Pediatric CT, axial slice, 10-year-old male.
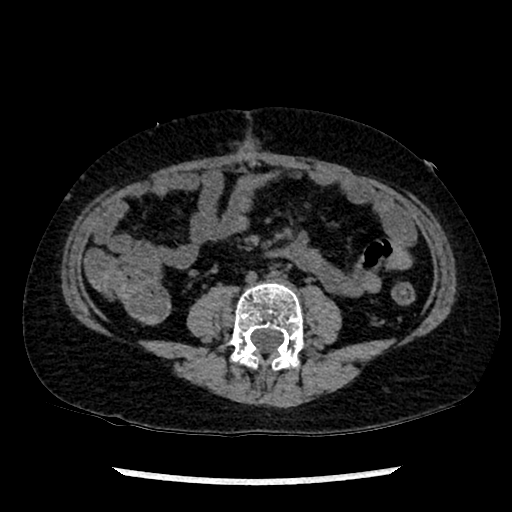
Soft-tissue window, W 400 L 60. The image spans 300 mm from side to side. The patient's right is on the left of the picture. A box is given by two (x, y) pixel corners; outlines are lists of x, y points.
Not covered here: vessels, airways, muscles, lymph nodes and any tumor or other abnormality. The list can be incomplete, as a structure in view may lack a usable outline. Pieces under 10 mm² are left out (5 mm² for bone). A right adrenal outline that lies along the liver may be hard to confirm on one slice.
Structures:
Small intestine at outline (120, 199) (127, 202) (128, 208) (116, 221) (113, 228) (116, 234) (123, 233) (125, 235) (124, 240) (126, 246) (119, 251) (113, 251) (94, 240) (93, 229) (102, 213) (110, 205); outline (211, 169) (220, 170) (224, 177) (216, 202) (218, 218) (228, 207) (237, 178) (245, 174) (273, 169) (317, 169) (358, 178) (391, 198) (409, 216) (416, 232) (416, 241) (409, 250) (414, 261) (406, 269) (383, 267) (379, 272) (382, 285) (377, 292) (345, 297) (329, 292) (315, 274) (285, 257) (264, 257) (264, 252) (285, 246) (304, 229) (309, 242) (321, 251) (325, 259) (347, 273) (364, 246) (386, 234) (380, 219) (368, 204) (355, 204) (336, 184) (317, 184) (305, 172) (300, 178) (280, 176) (257, 188) (252, 194) (249, 224) (244, 229) (201, 242) (195, 259) (186, 268) (167, 265) (157, 246) (175, 248) (189, 241) (190, 216) (198, 209) (202, 186) (193, 190) (170, 189) (163, 198) (153, 192) (139, 196) (130, 195) (130, 192) (159, 175) (200, 173). Large intestine at outline (139, 240) (153, 244) (163, 264) (161, 280) (171, 304) (167, 316) (155, 324) (137, 321) (118, 300) (110, 301) (104, 297) (88, 281) (83, 267) (84, 255) (91, 247) (117, 257); outline (398, 279) (407, 280) (415, 290) (415, 299) (409, 304) (401, 305) (395, 302) (391, 296) (390, 290) (392, 284). The urinary bladder is at (249, 160)-(255, 166). Skeleton: outline (264, 284) (283, 286) (297, 300) (301, 315) (302, 345) (297, 353) (295, 365) (280, 368) (273, 366) (273, 362) (280, 354) (278, 349) (284, 338) (280, 330) (264, 327) (258, 327) (250, 334) (254, 346) (252, 354) (255, 365) (242, 363) (232, 357) (235, 350) (232, 337) (238, 304) (249, 290). Outer skin contour: outline (270, 106) (315, 110) (361, 122) (392, 137) (434, 168) (473, 229) (497, 293) (499, 330) (474, 387) (457, 404) (430, 415) (368, 431) (321, 436) (225, 436) (155, 431) (91, 415) (58, 399) (41, 382) (28, 358) (22, 329) (22, 306) (36, 249) (69, 189) (98, 157) (140, 130) (201, 112).